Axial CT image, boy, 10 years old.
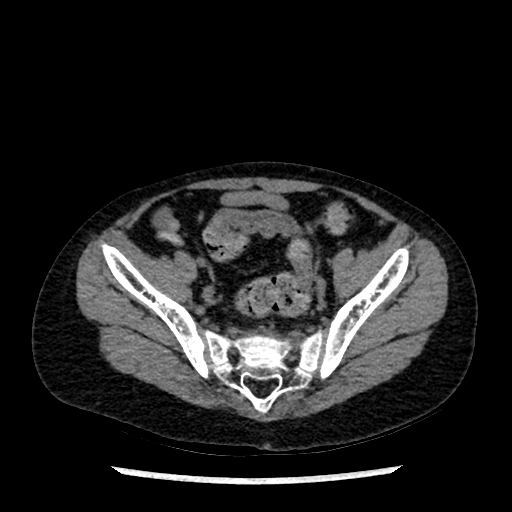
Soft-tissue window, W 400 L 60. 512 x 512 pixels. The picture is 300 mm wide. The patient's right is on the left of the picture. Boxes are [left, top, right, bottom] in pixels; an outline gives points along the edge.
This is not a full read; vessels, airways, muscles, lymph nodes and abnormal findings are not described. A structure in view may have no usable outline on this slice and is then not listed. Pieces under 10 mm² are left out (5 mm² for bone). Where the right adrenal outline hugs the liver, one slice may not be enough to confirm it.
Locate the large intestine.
Outline 172,219 176,219 179,222 179,227 176,232 185,242 183,245 177,245 165,239 158,240 155,237 155,234 160,230 164,230 166,228 166,224; outline 335,200 349,203 357,213 357,219 345,232 332,235 319,225 313,234 298,234 311,243 312,299 309,307 297,317 270,314 254,319 241,313 233,300 240,287 259,277 295,271 285,255 292,238 280,233 265,238 256,232 239,254 226,262 219,262 211,257 202,237 214,213 221,208 268,210 288,214 301,224 318,216 327,203.
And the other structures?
- Small intestine: [151, 204, 173, 229]
- Urinary bladder: [219, 190, 289, 210]
- Bones: outline 104,244 114,247 151,286 179,304 189,314 204,346 202,354 207,366 206,377 202,376 194,367 164,320 116,279 106,261 102,247; outline 206,332 211,332 229,342 225,351 226,362 234,368 240,361 241,355 239,349 232,343 239,338 261,337 282,342 286,340 291,347 281,360 285,368 278,369 281,377 278,391 298,386 306,381 298,375 296,369 300,366 303,344 308,338 319,333 321,343 315,371 304,387 283,391 265,411 261,411 238,389 227,385 217,376 with a hole 230,369 241,371 241,388 225,378 with a hole 245,376 251,376 253,379 277,376 280,382 269,396 259,399 243,384; outline 400,248 404,248 408,254 407,267 400,282 356,330 339,363 327,376 322,377 320,369 326,353 326,342 331,323 337,313 373,279
- Skin surface: outline 254,161 305,164 374,184 419,208 446,231 467,263 477,299 471,360 453,393 422,419 367,441 292,451 173,441 78,409 53,395 41,380 34,363 32,321 44,280 75,232 106,204 141,186 203,168